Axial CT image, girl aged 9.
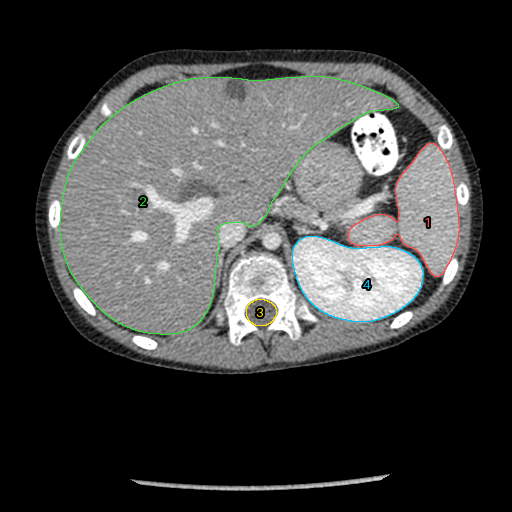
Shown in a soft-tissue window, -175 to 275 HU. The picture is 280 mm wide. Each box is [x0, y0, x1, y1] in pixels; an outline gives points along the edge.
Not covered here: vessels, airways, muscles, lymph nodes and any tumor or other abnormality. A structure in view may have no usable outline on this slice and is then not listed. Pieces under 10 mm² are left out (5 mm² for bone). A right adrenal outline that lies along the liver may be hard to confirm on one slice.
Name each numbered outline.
1: spleen
2: liver
3: spinal canal
4: left kidney
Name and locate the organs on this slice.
The spinal canal is at [246, 299, 276, 325]. The liver is at outline 300,76 346,80 393,99 398,107 365,113 314,145 296,164 266,215 257,224 249,226 243,222 228,222 217,229 219,249 213,294 207,311 196,325 178,333 148,333 122,325 105,314 71,274 59,231 66,178 93,134 130,102 181,80 202,77 265,80; 142.0 cm². The spleen is at outline 428,143 437,145 449,164 459,222 454,252 439,276 430,272 421,255 405,245 398,234 378,245 356,245 349,241 347,235 354,224 369,216 385,214 398,220 396,183; 22.0 cm². The stomach is at outline 324,142 332,142 347,149 355,157 362,171 361,184 354,199 334,212 321,211 305,202 294,181 294,173 303,158 314,147; 10.9 cm². Pancreas: [282, 199, 317, 221]; outline 357,198 359,198 359,200 354,205 333,219 327,220 323,217 324,214 332,214 344,209; [344, 218, 359, 228]; 2.5 cm². Large intestine: [351, 113, 398, 175]; 6.9 cm². The right adrenal gland is at outline 223,248 225,250 222,256 220,276 217,288 216,284 219,267 219,254. Left adrenal gland at [293, 224, 322, 234]. The left kidney is at outline 305,236 326,238 352,248 391,246 404,250 421,265 421,287 405,306 379,319 351,321 328,315 306,298 296,279 292,249; 25.3 cm². Bones at [49, 201, 60, 227]; [68, 135, 85, 158]; [74, 288, 95, 315]; [133, 336, 156, 349]; outline 261,255 274,259 281,265 289,289 295,296 295,307 305,304 315,320 299,316 296,308 294,315 300,334 297,339 293,339 282,329 268,328 275,319 278,308 270,299 257,297 244,309 244,316 256,329 243,335 236,344 230,339 229,317 225,303 230,287 230,273 233,266 241,260; [391, 312, 412, 327]; [438, 126, 452, 148]; [443, 259, 457, 284]; [456, 184, 468, 204]. Skin surface: outline 176,49 355,50 387,58 421,82 461,128 475,159 481,185 483,221 479,250 467,286 451,312 430,329 387,349 338,361 258,373 198,373 150,365 107,351 81,335 67,318 52,290 38,247 36,199 42,173 63,132 111,76 141,56.